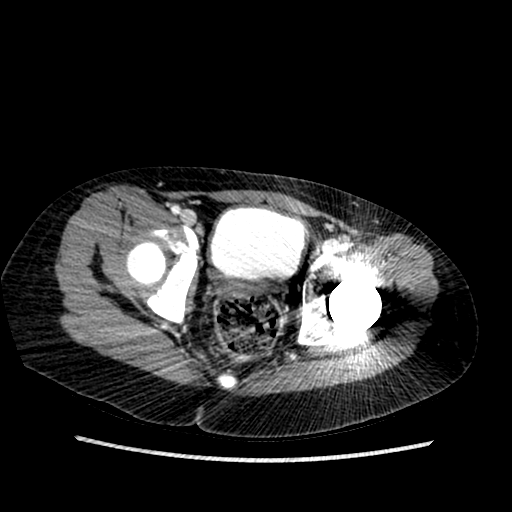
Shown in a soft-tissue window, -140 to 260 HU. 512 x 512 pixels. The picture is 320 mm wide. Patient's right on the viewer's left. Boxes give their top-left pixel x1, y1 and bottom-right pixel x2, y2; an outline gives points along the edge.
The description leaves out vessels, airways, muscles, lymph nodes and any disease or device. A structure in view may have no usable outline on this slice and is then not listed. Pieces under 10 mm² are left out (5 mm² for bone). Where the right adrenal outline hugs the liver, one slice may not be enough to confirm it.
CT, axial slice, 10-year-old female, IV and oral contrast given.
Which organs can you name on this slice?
Bladder, rectum and head of the right femur.
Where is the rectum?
Outline [232, 290, 264, 293, 273, 299, 282, 313, 281, 330, 273, 348, 248, 362, 233, 362, 224, 358, 212, 338, 213, 305, 220, 295].
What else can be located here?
Bladder: outline [237, 204, 266, 205, 293, 213, 306, 221, 309, 227, 307, 248, 299, 269, 290, 280, 275, 284, 239, 282, 221, 277, 211, 269, 207, 260, 210, 232, 219, 214]
Head of the right femur: x1=127 y1=243 x2=164 y2=283
Remaining bones: outline [186, 228, 189, 228, 195, 234, 197, 240, 198, 247, 195, 251, 197, 265, 185, 297, 185, 309, 182, 320, 176, 322, 159, 315, 147, 303, 149, 297, 154, 295, 161, 287, 181, 255, 172, 250, 166, 239, 155, 235, 153, 232, 165, 229, 167, 230, 167, 238, 171, 242, 174, 244, 179, 241, 187, 246, 188, 236]; x1=219 y1=375 x2=235 y2=387; outline [324, 254, 347, 264, 351, 262, 362, 265, 369, 272, 372, 285, 380, 296, 381, 311, 379, 317, 359, 333, 358, 338, 344, 337, 319, 345, 302, 344, 298, 341, 298, 336, 302, 324, 304, 282, 312, 282, 317, 298, 324, 296, 325, 313, 322, 313, 321, 317, 331, 322, 333, 320, 328, 307, 329, 295, 343, 281, 339, 278, 336, 268, 325, 264, 312, 274, 310, 272, 310, 265]
Body surface (skin): outline [142, 166, 212, 166, 284, 174, 332, 186, 401, 216, 445, 254, 467, 283, 478, 320, 478, 341, 471, 363, 452, 385, 415, 405, 336, 431, 291, 438, 226, 437, 190, 427, 147, 423, 78, 395, 34, 372, 23, 360, 10, 326, 1, 297, 1, 269, 32, 223, 62, 194, 97, 176]